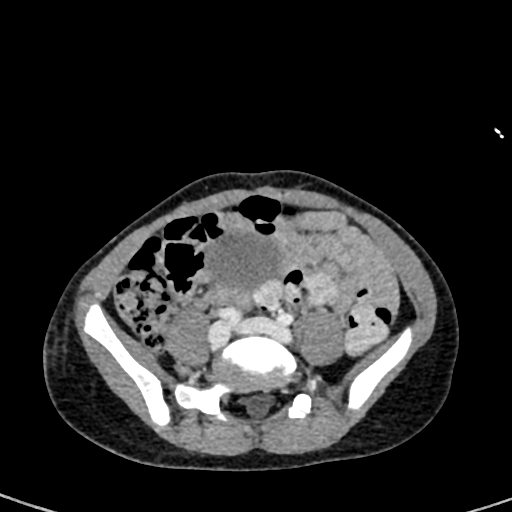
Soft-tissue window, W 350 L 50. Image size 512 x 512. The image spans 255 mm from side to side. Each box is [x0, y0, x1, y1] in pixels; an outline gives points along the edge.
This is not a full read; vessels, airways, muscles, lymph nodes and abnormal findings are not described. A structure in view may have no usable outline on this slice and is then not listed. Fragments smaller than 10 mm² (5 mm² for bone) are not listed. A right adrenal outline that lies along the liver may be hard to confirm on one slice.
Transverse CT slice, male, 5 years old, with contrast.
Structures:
| Structure | Location |
|---|---|
| Large intestine | outline 151,235 159,236 162,240 161,249 155,254 154,269 166,281 177,304 167,327 166,348 161,354 155,354 143,345 131,327 121,318 113,300 114,282 124,272 138,248; outline 295,266 302,266 308,275 322,273 335,278 338,283 335,303 333,305 311,306 284,303 269,312 259,311 254,307 247,313 243,313 236,306 226,304 227,296 234,290 255,290 274,278 280,280 290,268; [344, 287, 393, 357] |
| Small intestine | outline 254,194 302,210 338,211 352,220 374,242 395,272 399,292 396,314 390,307 373,302 373,288 369,285 357,287 346,312 337,314 334,308 339,299 340,283 334,275 325,271 308,273 302,264 297,263 277,277 280,263 278,247 269,238 240,227 227,231 204,254 208,273 233,289 224,296 225,306 214,318 205,316 194,306 182,308 167,279 156,269 157,254 164,246 161,228 176,218 216,210 |
| Urinary bladder | outline 237,229 265,238 272,242 277,249 278,263 275,273 257,287 240,287 226,283 215,277 208,269 206,261 208,250 220,238 |
| Skeleton | outline 93,305 99,307 111,330 133,359 159,381 162,398 168,409 169,419 165,424 160,425 152,419 141,390 133,378 105,346 84,330 86,316; outline 218,384 227,388 228,390 223,392 219,396 218,402 219,412 224,417 224,419 219,418 216,414 206,413 197,407 184,407 178,402 176,397 175,392 176,388 179,385 194,388 198,391 203,391 211,389; [223, 336, 295, 374]; [288, 394, 310, 418]; outline 408,329 410,331 410,342 403,357 384,374 359,407 349,407 350,389 354,380 364,370 379,359 |
| Outer skin contour | outline 273,170 312,174 369,202 401,225 437,265 453,298 458,325 458,349 451,384 438,412 418,433 386,451 278,470 213,471 151,466 116,455 83,437 54,407 43,369 43,346 48,324 68,282 116,234 187,184 217,173 |